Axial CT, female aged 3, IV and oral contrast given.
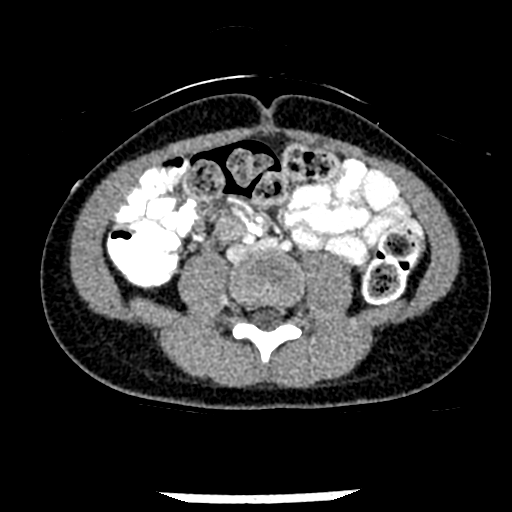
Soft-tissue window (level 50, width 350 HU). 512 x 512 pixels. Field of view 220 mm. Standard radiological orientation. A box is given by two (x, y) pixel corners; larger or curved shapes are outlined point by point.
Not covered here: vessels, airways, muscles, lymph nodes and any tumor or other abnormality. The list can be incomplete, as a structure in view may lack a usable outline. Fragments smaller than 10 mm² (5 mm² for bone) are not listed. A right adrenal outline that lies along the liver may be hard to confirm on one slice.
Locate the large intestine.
Outline (143, 217) (165, 226) (180, 240) (177, 269) (166, 283) (155, 287) (137, 286) (125, 279) (112, 263) (105, 244) (106, 235) (111, 228); outline (241, 138) (263, 141) (279, 153) (291, 141) (322, 147) (340, 159) (341, 167) (325, 181) (294, 183) (287, 199) (271, 208) (260, 208) (230, 195) (199, 201) (183, 191) (188, 154); outline (399, 224) (409, 227) (420, 239) (423, 246) (421, 255) (407, 276) (405, 289) (399, 297) (386, 303) (371, 304) (364, 299) (361, 290) (366, 266) (383, 232).
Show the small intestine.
Outline (176, 154) (185, 157) (180, 188) (188, 197) (197, 202) (208, 202) (228, 196) (258, 209) (282, 206) (296, 184) (327, 182) (342, 169) (345, 158) (355, 158) (370, 170) (382, 172) (398, 186) (423, 229) (426, 243) (424, 245) (408, 224) (391, 225) (378, 236) (360, 275) (329, 253) (299, 250) (279, 228) (264, 235) (240, 235) (216, 252) (194, 253) (174, 230) (150, 217) (141, 216) (111, 225) (112, 216) (138, 177) (155, 162).
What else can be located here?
Bones: outline (238, 323) (252, 324) (258, 329) (266, 332) (273, 331) (281, 325) (291, 324) (298, 328) (301, 333) (299, 337) (294, 339) (287, 339) (280, 343) (271, 351) (267, 361) (263, 361) (257, 346) (248, 337) (236, 338) (233, 335) (232, 331)
Skin surface: outline (226, 92) (260, 97) (305, 94) (347, 106) (385, 130) (450, 187) (481, 239) (489, 267) (490, 302) (479, 338) (466, 357) (447, 375) (416, 393) (378, 403) (321, 409) (204, 409) (143, 399) (112, 389) (85, 372) (62, 349) (46, 319) (40, 274) (48, 232) (67, 195) (104, 157) (158, 116) (191, 100)